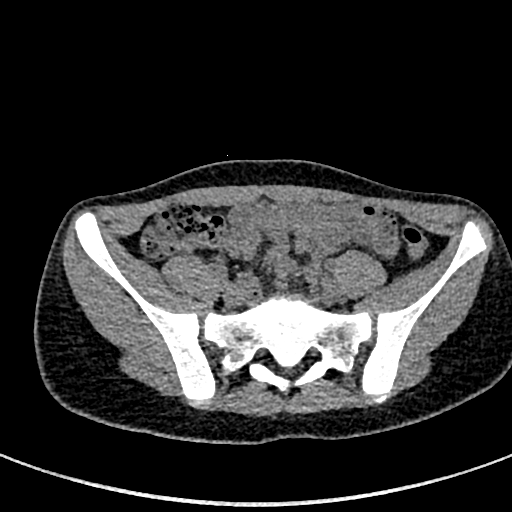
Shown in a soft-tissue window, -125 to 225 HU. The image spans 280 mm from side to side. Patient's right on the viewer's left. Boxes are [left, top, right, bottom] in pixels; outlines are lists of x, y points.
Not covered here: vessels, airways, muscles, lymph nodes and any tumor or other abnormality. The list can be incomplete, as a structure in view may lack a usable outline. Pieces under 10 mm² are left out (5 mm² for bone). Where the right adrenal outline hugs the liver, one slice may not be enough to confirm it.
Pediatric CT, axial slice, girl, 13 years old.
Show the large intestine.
Outline 178,202 197,204 203,213 218,213 225,217 225,233 220,246 214,249 201,248 192,253 171,255 158,260 147,259 142,254 139,245 145,224 156,211 168,204; outline 405,225 417,226 429,241 427,248 417,259 411,257 408,252 408,244 402,237 402,227.
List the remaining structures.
Small intestine: outline 251,201 380,204 391,209 399,219 399,250 393,259 386,260 362,247 347,245 325,258 318,291 306,288 297,269 287,288 277,290 264,259 270,242 263,239 255,261 233,257 226,260 233,278 252,272 259,282 260,297 243,297 218,281 211,262 226,239 228,211 236,204
Skeleton: outline 86,213 95,218 102,241 115,266 142,298 154,307 170,313 196,315 199,326 197,342 214,380 211,397 196,400 186,396 172,354 159,330 132,295 83,248 75,224; outline 282,298 298,300 331,314 367,313 371,321 370,335 358,343 347,371 329,367 310,382 296,384 315,363 322,360 322,353 313,345 293,365 282,365 267,347 262,346 235,369 225,367 223,360 230,350 205,337 208,314 241,314 271,299; outline 253,364 259,364 265,367 275,376 286,380 288,384 284,389 281,389 272,383 267,381 261,381 255,378 250,373 250,366; outline 468,222 473,223 478,229 485,248 465,261 449,276 416,318 399,355 391,388 381,394 367,393 362,381 364,368 377,342 378,316 381,313 409,307 438,282 450,266
Outer skin contour: outline 238,159 317,162 397,188 458,196 483,209 510,246 510,373 477,397 431,419 384,433 343,440 295,439 241,446 190,443 108,427 63,407 49,393 40,376 33,326 41,275 54,235 66,213 87,198 139,188 198,166